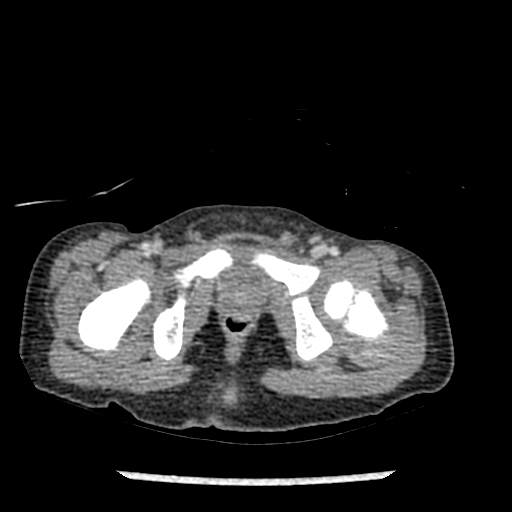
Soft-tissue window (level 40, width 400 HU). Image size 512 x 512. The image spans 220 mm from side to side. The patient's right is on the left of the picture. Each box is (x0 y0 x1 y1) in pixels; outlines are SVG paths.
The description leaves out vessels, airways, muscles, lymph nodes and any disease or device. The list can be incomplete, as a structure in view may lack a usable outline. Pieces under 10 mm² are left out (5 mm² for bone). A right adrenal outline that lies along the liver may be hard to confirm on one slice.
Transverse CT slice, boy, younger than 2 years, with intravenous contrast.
Structures:
The urinary bladder is at outline M229 266H247L258 268L265 277V291L261 292L240 285H235L218 290L216 288V276L224 268Z. The rectum is at outline M223 313L252 314L256 318L255 327L242 342L238 344H233L226 338L221 328L220 320L221 315Z. Prostate: outline M228 292H249L257 297L258 302L254 306L247 309L225 308L221 306L220 300L222 295Z. The right proximal femur is at outline M139 280H144L147 283L151 298L140 307L117 343L109 349L85 344L78 332L79 319L85 307L102 293Z. The left proximal femur is at outline M343 280L352 282L366 291L371 297L387 324V329L383 334L368 337L356 333L342 326L326 312L323 307V301L328 289L332 284Z. The other bones are at outline M180 298L185 302L183 305L184 318L182 323V343L179 351L172 358L165 359L156 352L154 347V323L162 312L171 308Z; outline M215 249L224 250L231 258V263L212 277L196 275L189 281V284L187 286H183L175 276L176 274L181 273L179 270L187 267L194 262H198L208 252Z; outline M259 254L272 255L293 264L315 267L318 269L319 273L309 287L303 291L291 295L285 283L273 278L262 266L253 261Z; outline M304 296L307 298L314 315L330 335L332 340L331 345L327 349L308 360L303 359L298 354L296 349V323L292 308V302L295 299Z. Outer skin contour at outline M220 204L286 208L346 234L396 244L419 257L437 280L449 319L453 366L447 380L434 391L368 417L270 434L157 427L118 409L79 407L41 390L22 357L20 330L28 278L44 246L57 234L80 224L111 222L145 228L192 208Z.